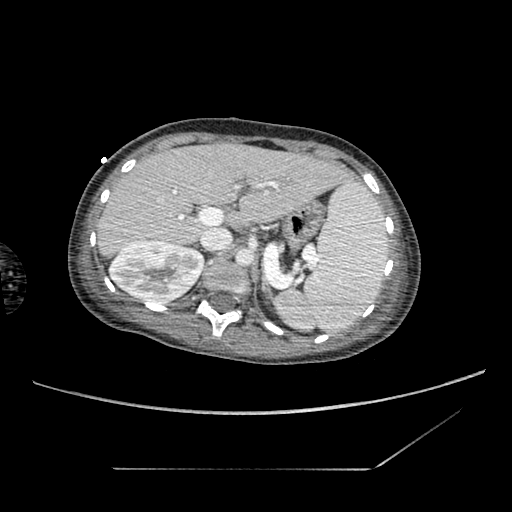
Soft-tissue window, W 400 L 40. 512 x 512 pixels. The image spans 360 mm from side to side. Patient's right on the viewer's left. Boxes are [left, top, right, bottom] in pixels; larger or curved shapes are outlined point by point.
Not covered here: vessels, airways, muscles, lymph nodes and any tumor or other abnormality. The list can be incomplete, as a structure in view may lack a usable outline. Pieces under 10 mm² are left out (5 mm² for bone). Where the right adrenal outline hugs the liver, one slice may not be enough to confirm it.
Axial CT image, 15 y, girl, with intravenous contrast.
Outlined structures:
| Organ or tissue | Where |
|---|---|
| Liver | outline 208,143 231,143 312,156 341,168 352,178 275,220 255,223 241,231 226,225 213,225 191,244 146,238 124,245 111,257 102,256 97,247 98,223 121,180 140,163 160,152 |
| Right kidney | outline 140,241 168,242 198,251 204,259 199,276 183,294 169,301 154,301 128,293 112,279 109,267 122,250 |
| Spinal canal | outline 217,293 227,293 232,296 235,302 233,307 228,310 219,310 215,308 211,303 211,298 213,295 |
| Left adrenal gland | [261, 269, 272, 299] |
| Spleen | outline 350,181 358,181 368,188 383,215 387,251 379,287 363,312 337,331 325,332 318,327 310,331 294,329 279,317 272,301 277,294 289,288 303,291 306,277 317,266 317,243 326,221 330,196 334,189 |
| Stomach | outline 314,200 319,201 324,207 324,216 321,226 316,233 294,254 292,253 282,230 283,220 292,212 |
| Bones | [90, 232, 95, 245]; [101, 190, 109, 202]; [105, 278, 114, 291]; [122, 160, 135, 172]; [145, 300, 166, 311]; outline 204,300 213,310 220,315 227,312 239,311 239,318 235,321 231,321 223,329 219,336 214,335 212,322 208,317 198,311 200,304; [264, 322, 282, 334]; [315, 335, 327, 342]; [362, 304, 373, 316]; [364, 174, 378, 192]; [384, 260, 392, 275]; [385, 217, 393, 233] |
| Skin surface | [1, 244, 25, 307]; outline 194,118 240,118 320,130 354,145 382,169 409,216 420,256 415,297 407,314 391,334 365,351 337,361 263,365 194,353 123,331 104,323 83,305 70,280 68,244 76,209 88,182 106,158 134,138 159,126 |